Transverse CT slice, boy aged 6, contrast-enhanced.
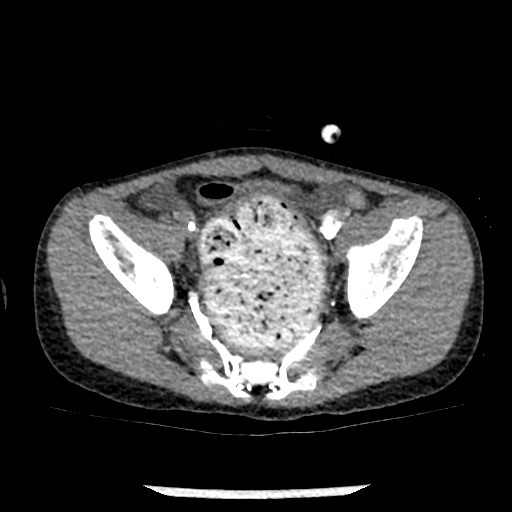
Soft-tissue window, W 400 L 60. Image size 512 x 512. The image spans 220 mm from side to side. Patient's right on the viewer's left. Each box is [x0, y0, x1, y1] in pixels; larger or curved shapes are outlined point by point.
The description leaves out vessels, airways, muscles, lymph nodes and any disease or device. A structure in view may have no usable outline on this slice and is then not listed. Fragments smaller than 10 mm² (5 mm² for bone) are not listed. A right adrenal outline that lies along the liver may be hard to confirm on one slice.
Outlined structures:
Large intestine: [152, 185, 182, 205]; [338, 185, 368, 209]; 1.9 cm². Urinary bladder: outline 253,180 277,182 285,184 289,188 287,190 283,190 268,186 249,187 243,189 225,201 211,205 204,205 200,203 196,197 196,189 199,185 205,182 221,181 242,183; 2.2 cm². Rectum at outline 251,194 280,198 301,216 319,247 326,276 321,305 308,330 284,349 264,355 241,353 228,346 217,334 204,301 198,253 198,237 204,224; 29.7 cm². Bones: outline 96,215 109,217 133,242 165,265 173,285 173,297 167,311 159,314 150,311 107,268 90,236 89,223; outline 202,360 210,364 212,369 220,377 230,380 235,379 249,362 257,361 268,362 272,371 278,378 291,383 295,383 311,370 313,370 312,373 317,378 313,389 294,390 279,399 271,399 267,396 278,389 276,383 271,381 253,383 247,379 241,379 237,383 237,388 248,395 248,397 238,397 231,393 222,384 206,384 202,380 201,377 205,372 201,367 200,363; outline 412,216 421,220 422,236 410,270 399,287 375,312 367,317 358,317 352,311 347,297 348,251 353,246 368,245 383,237 395,219 407,219. Skin surface at outline 239,146 278,148 421,184 444,194 461,209 473,229 481,254 483,316 479,339 469,362 448,385 420,399 373,411 327,414 295,421 258,421 234,415 155,411 125,405 73,383 50,362 36,329 32,288 40,237 56,205 69,192 90,182.